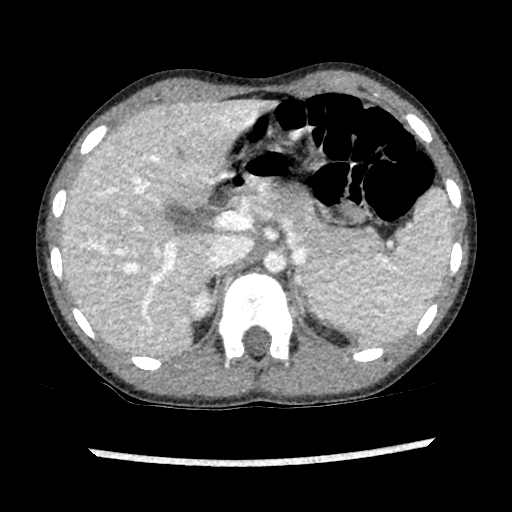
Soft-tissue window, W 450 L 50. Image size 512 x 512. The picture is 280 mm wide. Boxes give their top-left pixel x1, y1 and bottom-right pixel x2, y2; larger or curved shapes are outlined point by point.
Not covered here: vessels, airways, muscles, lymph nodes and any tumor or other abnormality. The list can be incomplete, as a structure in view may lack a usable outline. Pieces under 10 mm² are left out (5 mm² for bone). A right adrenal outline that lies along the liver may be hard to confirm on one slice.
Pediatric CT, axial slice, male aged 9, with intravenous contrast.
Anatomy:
Liver: outline [235, 99, 270, 100, 273, 103, 237, 132, 221, 169, 199, 205, 169, 201, 164, 206, 165, 218, 178, 236, 213, 236, 207, 251, 211, 271, 187, 307, 191, 344, 186, 350, 172, 355, 145, 355, 119, 349, 110, 344, 85, 317, 66, 280, 62, 260, 64, 211, 78, 170, 108, 134, 141, 110, 172, 102]
Gallbladder: x1=165 y1=203 x2=213 y2=233
Right kidney: x1=189 y1=287 x2=213 y2=320
Duodenum: outline [238, 168, 248, 179, 259, 185, 258, 189, 250, 193, 240, 195, 234, 203, 226, 209, 218, 210, 205, 207, 203, 205, 203, 202, 210, 193, 219, 175]
Right adrenal gland: x1=205 y1=270 x2=222 y2=302
Spinal canal: x1=241 y1=325 x2=271 y2=356
Stomach: x1=241 y1=141 x2=304 y2=183
Pancreas: outline [288, 186, 297, 188, 310, 200, 315, 216, 323, 224, 337, 229, 371, 228, 385, 244, 385, 251, 377, 256, 343, 257, 309, 264, 305, 247, 287, 236, 274, 221, 258, 217, 249, 202, 254, 194]
Large intestine: outline [320, 92, 351, 93, 385, 107, 430, 156, 436, 170, 435, 180, 415, 199, 406, 216, 394, 222, 382, 222, 372, 214, 364, 199, 364, 177, 369, 167, 384, 157, 381, 151, 356, 162, 318, 161, 296, 140, 264, 140, 253, 134, 254, 120, 277, 102]
Left adrenal gland: x1=294 y1=286 x2=304 y2=314
Spleen: outline [434, 186, 441, 188, 451, 203, 453, 237, 442, 283, 423, 315, 406, 335, 392, 342, 334, 326, 298, 284, 296, 270, 336, 260, 380, 258, 390, 254, 396, 248, 397, 232, 414, 220, 418, 199]
Small intestine: outline [379, 152, 382, 156, 367, 166, 360, 184, 363, 203, 369, 213, 368, 221, 357, 227, 332, 226, 322, 221, 317, 216, 314, 203, 306, 190, 306, 178, 309, 171, 322, 163, 354, 164, 362, 162]
Left kidney: x1=306 y1=297 x2=326 y2=320
Skeleton: x1=50 y1=248 x2=62 y2=275; x1=52 y1=191 x2=65 y2=215; x1=73 y1=309 x2=93 y2=336; outline [100, 126, 103, 126, 105, 128, 105, 133, 102, 138, 89, 151, 83, 153, 81, 147, 84, 140, 93, 130]; x1=132 y1=356 x2=159 y2=369; outline [252, 273, 272, 278, 285, 295, 292, 326, 287, 343, 287, 356, 284, 359, 271, 354, 271, 336, 265, 328, 257, 324, 244, 331, 241, 338, 243, 345, 241, 355, 232, 358, 226, 355, 220, 332, 224, 298, 231, 285, 240, 277]; x1=354 y1=348 x2=382 y2=361; outline [410, 114, 417, 117, 425, 124, 431, 135, 429, 141, 422, 139, 412, 128, 407, 120, 407, 116]; x1=416 y1=305 x2=436 y2=333; x1=446 y1=180 x2=460 y2=206; x1=450 y1=244 x2=461 y2=271
Outer skin contour: outline [325, 62, 364, 66, 405, 89, 435, 120, 465, 171, 475, 206, 476, 249, 469, 285, 452, 323, 437, 343, 400, 379, 383, 391, 358, 401, 310, 407, 254, 403, 231, 409, 182, 409, 146, 403, 113, 388, 78, 354, 62, 333, 44, 295, 38, 272, 36, 228, 40, 204, 48, 180, 69, 143, 82, 125, 112, 96, 150, 74, 196, 69, 257, 78]